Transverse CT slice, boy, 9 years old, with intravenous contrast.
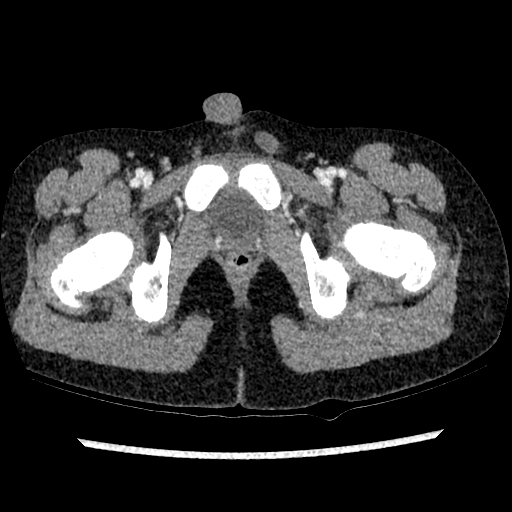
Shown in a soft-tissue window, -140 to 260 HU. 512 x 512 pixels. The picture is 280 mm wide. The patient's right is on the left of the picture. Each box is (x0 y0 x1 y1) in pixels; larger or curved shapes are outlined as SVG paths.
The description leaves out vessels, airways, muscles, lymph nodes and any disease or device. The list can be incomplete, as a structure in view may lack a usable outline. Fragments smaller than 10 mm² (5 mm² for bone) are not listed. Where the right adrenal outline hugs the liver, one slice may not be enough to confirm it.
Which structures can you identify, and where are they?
| Label | Position |
|---|---|
| Upper right femur | outline M109 231L122 232L131 240L133 253L127 265L115 279L108 283L93 291L76 293L74 298L82 303L80 308L65 304L52 288L51 272L62 262L64 256L94 236Z |
| Bladder | (208 186 263 238) |
| Rectum | (226 252 252 280) |
| Gonad | (254 129 279 153) |
| Upper left femur | outline M358 222L378 223L423 238L429 245L435 262L429 280L420 289L408 291L404 288L400 277H391L359 263L342 242L344 232Z |
| Remaining bones | (129 235 171 322); (185 164 228 211); (238 163 281 210); outline M305 233L309 236L321 260L332 257L341 262L349 276L346 285L345 306L340 313L331 318L319 315L311 303L305 262L300 249V242Z |
| Body surface (skin) | outline M217 94H229L251 109L309 126L394 129L423 136L447 149L470 173L485 196L510 256V299L490 347L459 370L417 387L366 401H327L288 411L152 405L66 385L30 369L18 349L1 299V212L21 162L43 143L66 134L103 128L159 130L188 123L200 114L208 99Z |